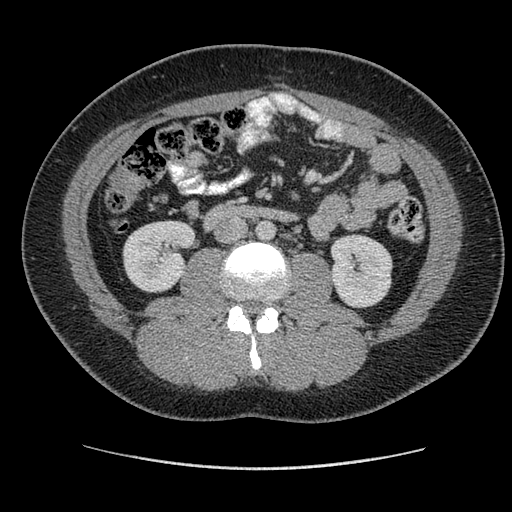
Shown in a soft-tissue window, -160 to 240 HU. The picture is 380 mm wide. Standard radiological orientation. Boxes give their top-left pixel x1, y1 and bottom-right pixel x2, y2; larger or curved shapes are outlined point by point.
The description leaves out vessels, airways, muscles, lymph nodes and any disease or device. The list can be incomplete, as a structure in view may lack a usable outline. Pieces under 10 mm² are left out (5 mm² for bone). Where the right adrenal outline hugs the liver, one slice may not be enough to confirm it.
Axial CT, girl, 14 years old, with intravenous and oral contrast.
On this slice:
[{"structure": "duodenum", "location": ["outline [229, 204, 246, 204, 252, 206, 273, 208, 297, 214, 298, 216, 295, 220, 290, 222, 277, 219, 255, 217, 227, 218, 218, 222, 211, 229, 206, 230, 203, 225, 206, 214, 213, 208]"]},
{"structure": "small intestine", "location": ["x1=111 y1=219 x2=129 y2=234", "outline [189, 147, 201, 151, 206, 156, 207, 163, 202, 165, 200, 170, 201, 175, 207, 180, 225, 180, 246, 167, 250, 168, 252, 171, 249, 176, 239, 184, 219, 193, 184, 193, 177, 188, 170, 169, 174, 158, 182, 150]", "outline [273, 92, 291, 94, 325, 116, 357, 126, 387, 140, 402, 159, 400, 167, 395, 173, 382, 173, 374, 168, 370, 154, 365, 148, 319, 139, 314, 133, 316, 126, 312, 122, 289, 114, 280, 114, 271, 122, 269, 127, 272, 139, 258, 143, 244, 152, 239, 151, 237, 139, 250, 118, 247, 104]", "outline [369, 178, 384, 184, 389, 180, 398, 180, 407, 187, 407, 194, 402, 199, 380, 206, 377, 209, 375, 220, 371, 224, 359, 229, 347, 229, 337, 222, 324, 240, 316, 241, 304, 222, 308, 214, 330, 194, 351, 192]"]},
{"structure": "large intestine", "location": ["outline [233, 106, 244, 109, 247, 119, 240, 131, 227, 138, 219, 150, 213, 152, 188, 147, 180, 151, 171, 158, 161, 177, 142, 189, 125, 212, 118, 215, 104, 210, 104, 185, 108, 174, 132, 150, 147, 144, 159, 126, 217, 117]", "x1=388 y1=194 x2=423 y2=243"]},
{"structure": "right kidney", "location": ["outline [164, 220, 175, 220, 187, 224, 193, 234, 193, 241, 178, 251, 182, 259, 182, 267, 175, 283, 165, 291, 144, 291, 135, 287, 126, 275, 123, 259, 124, 245, 129, 235, 137, 228]"]},
{"structure": "left kidney", "location": ["outline [349, 235, 366, 236, 385, 247, 390, 253, 389, 287, 379, 300, 365, 307, 353, 307, 346, 303, 339, 296, 334, 285, 333, 262, 329, 250, 336, 240]"]},
{"structure": "bones", "location": ["x1=225 y1=242 x2=284 y2=277", "x1=227 y1=306 x2=251 y2=334", "outline [252, 337, 255, 341, 257, 355, 261, 362, 261, 365, 257, 369, 255, 369, 252, 366, 249, 357, 249, 353, 252, 347]", "x1=256 y1=307 x2=278 y2=333"]},
{"structure": "skin surface", "location": ["outline [218, 44, 320, 48, 368, 60, 427, 95, 463, 134, 485, 173, 497, 206, 503, 236, 503, 277, 497, 304, 485, 331, 470, 353, 450, 371, 389, 405, 338, 421, 297, 423, 263, 417, 184, 421, 150, 413, 114, 394, 75, 360, 50, 328, 32, 296, 22, 261, 24, 213, 32, 184, 46, 155, 69, 123, 96, 97, 123, 78, 178, 52]"]}]